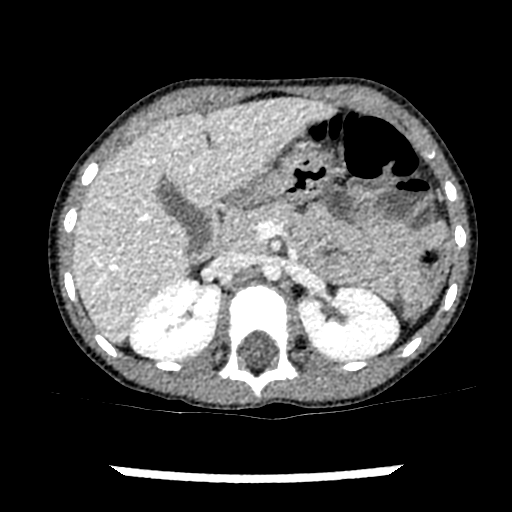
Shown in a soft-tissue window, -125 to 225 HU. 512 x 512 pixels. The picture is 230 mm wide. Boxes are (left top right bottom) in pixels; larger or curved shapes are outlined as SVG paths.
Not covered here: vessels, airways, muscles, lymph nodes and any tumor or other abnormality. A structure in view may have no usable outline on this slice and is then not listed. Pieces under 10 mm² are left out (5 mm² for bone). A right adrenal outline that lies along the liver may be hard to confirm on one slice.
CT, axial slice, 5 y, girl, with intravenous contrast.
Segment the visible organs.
Spinal canal: (236 331 276 369)
Liver: outline M284 97L320 102L331 106L336 113L313 122L258 173L207 205L192 203L167 173L158 176L155 183L157 203L185 234V256L191 267L143 303L132 318L123 343L107 339L84 304L73 265L80 212L99 173L144 132L161 122L240 103Z
Gallbladder: outline M164 174L174 182L182 195L192 205L203 211L209 224L210 235L207 243L201 249L189 253L187 252L189 238L186 232L179 221L168 213L160 204L158 198V182Z
Stomach: outline M299 146L325 148L333 153L335 174L324 192L307 203L292 205L269 200L247 207L234 215V210L223 197L259 175L283 154Z
Pancreas: outline M274 202L284 204L290 210L291 215L283 225L267 218L257 219L254 222L253 233L257 238L267 242L268 249L266 251L220 253L224 247L226 237L233 224L234 218L250 208Z
Duodenum: outline M217 202L225 203L232 212L230 226L225 234L222 247L217 253L204 261L200 263H192L190 260L191 254L203 250L209 243L212 234V225L206 214L205 209L207 206Z
Small intestine: outline M339 173L370 182H390L395 178L406 179L419 174L430 183L437 211L446 222L450 237L430 244L417 255L418 287L414 300H391L358 283H330L300 263L297 252L285 243L284 229L294 215L292 208L320 199Z
Large intestine: outline M341 110L375 114L393 123L417 150L419 167L409 176L396 175L388 180L360 179L349 174L331 148L307 135L308 129L314 124L331 119Z; outline M445 240L451 245V262L447 278L434 302L423 311L411 325L404 314L403 304L404 302H415L418 298L420 287L418 260L426 249Z
Right kidney: outline M184 280H193L201 285L215 284L221 289L212 340L200 354L187 361H162L137 353L129 339L134 319L154 296Z
Left kidney: outline M346 286L362 287L373 292L392 311L400 331L393 344L376 357L333 362L321 355L310 342L298 305L305 295L314 296L326 304L334 298L338 288Z
Bones: (64 209 76 231); (64 272 74 299); (81 163 97 185); (95 335 116 356); (157 361 180 370); outline M258 286L272 290L284 301L287 316L285 353L296 375L291 379L287 377L269 381L257 395L245 381L233 380L229 376L224 378L220 372L228 363L232 353L229 331L231 303L238 293Z with a hole M254 329L266 331L280 348L278 366L257 378L238 368L235 354V348L241 339Z; (343 361 365 370); (402 337 420 356); (444 284 457 309); (445 181 456 200); (454 225 466 246)
Skin surface: outline M330 76L371 80L405 98L440 136L465 179L475 210L477 254L467 299L448 334L424 360L388 389L364 401L339 407L276 405L239 410L207 409L148 395L115 380L84 353L70 334L58 309L50 280V219L60 188L75 162L122 112L166 85L199 78Z